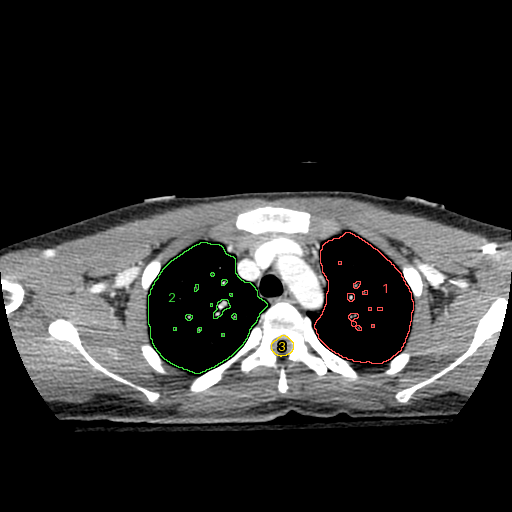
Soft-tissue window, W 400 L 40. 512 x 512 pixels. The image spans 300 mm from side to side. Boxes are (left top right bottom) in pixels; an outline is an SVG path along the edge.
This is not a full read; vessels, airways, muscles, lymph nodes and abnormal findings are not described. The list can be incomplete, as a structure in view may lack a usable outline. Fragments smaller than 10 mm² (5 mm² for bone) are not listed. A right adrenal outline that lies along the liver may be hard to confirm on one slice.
Transverse CT slice, girl, 13 years old, with intravenous contrast.
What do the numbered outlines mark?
1: left lung
2: right lung
3: spinal canal
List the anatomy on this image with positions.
| Label | Position |
|---|---|
| Spinal canal | (271 335 293 356) |
| Right lung | outline M200 242L219 244L233 256L237 275L255 287L257 295L267 306L243 344L231 356L214 367L194 373L170 363L154 347L148 324V295L162 269Z with a hole M222 299H226L230 306L214 318L217 303Z; 36.3 cm² |
| Left lung | outline M345 232L358 236L377 249L401 273L411 292L413 310L405 342L400 351L382 363L342 357L318 338L314 328L326 303L328 290V281L320 263V250L325 242Z; 32.4 cm² |
| Esophagus | (284 291 291 299) |
| Bones | (2 279 23 313); outline M59 319L68 321L76 329L82 347L94 361L108 372L125 380L128 383L115 379L95 368L79 350L68 341L56 338L50 339L52 336L48 328L51 323Z; (139 388 158 401); outline M155 261L159 263V271L149 285L146 288H144L141 283L144 270L152 262Z; outline M146 345L149 346L157 354L160 361V365L163 370L162 372L152 367L143 355L142 347Z; outline M286 304L297 311L327 350L351 368L355 378L344 376L329 367L324 374L319 375L303 361L290 359L293 344L285 334H282L275 337L270 344L275 356L274 366L258 365L247 371L242 369V362L260 346L258 343L233 361L214 384L201 391L192 390L191 387L198 378L233 358L245 345L255 328L264 330L263 316L268 310Z; (236 206 310 234); (278 370 287 392); (387 354 408 374); outline M498 298H504L506 300L504 313L502 315V321L500 323V329L493 333L472 354L457 365L432 381L416 389L406 401H400L396 397L399 392L430 379L447 368L467 351L474 338V334L479 321Z; (403 267 422 295) |
| Skin surface | outline M289 191H348L387 198L412 196L500 226L510 233L511 282L491 356L475 388L453 416L393 421L365 415L351 417L343 412L329 416L319 411L308 415L290 411L273 421L218 418L183 423L150 417L126 424L61 419L56 415L29 375L8 318L1 311L4 306L0 284L2 248L146 198Z |